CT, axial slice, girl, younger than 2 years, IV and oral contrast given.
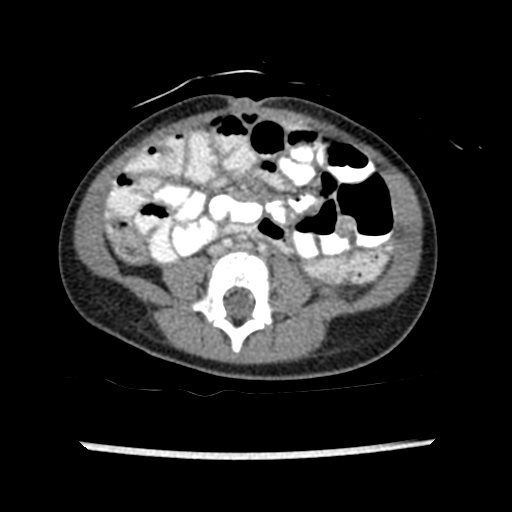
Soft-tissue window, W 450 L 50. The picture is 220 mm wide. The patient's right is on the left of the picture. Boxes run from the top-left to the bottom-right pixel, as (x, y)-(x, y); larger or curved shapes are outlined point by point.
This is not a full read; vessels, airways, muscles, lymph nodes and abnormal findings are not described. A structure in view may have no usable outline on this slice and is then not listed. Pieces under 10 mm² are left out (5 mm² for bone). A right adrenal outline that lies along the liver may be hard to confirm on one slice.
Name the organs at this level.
Small intestine, large intestine and left kidney.
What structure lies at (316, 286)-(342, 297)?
Left kidney.
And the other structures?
- Small intestine: outline (236, 113) (261, 113) (320, 128) (370, 156) (390, 193) (391, 240) (379, 247) (299, 259) (294, 254) (288, 227) (270, 217) (263, 217) (224, 224) (215, 232) (213, 241) (191, 257) (174, 262) (151, 262) (148, 248) (137, 230) (124, 220) (113, 221) (104, 214) (112, 183) (136, 153) (154, 140)
- Large intestine: (106, 219)-(148, 264); outline (265, 218) (273, 219) (279, 222) (285, 228) (287, 239) (292, 249) (292, 253) (289, 256) (284, 256) (280, 250) (271, 242) (260, 237) (253, 235) (227, 235) (222, 230) (226, 224) (257, 223); (302, 246)-(391, 282)
- Bones: outline (235, 252) (253, 255) (264, 263) (267, 270) (267, 303) (271, 319) (269, 324) (249, 333) (241, 342) (238, 351) (233, 350) (232, 340) (223, 329) (215, 326) (202, 311) (193, 308) (194, 304) (207, 296) (216, 262) with a hole (233, 285) (248, 288) (255, 298) (253, 318) (237, 329) (224, 318) (226, 312) (222, 302) (225, 291)
- Skin surface: outline (200, 94) (223, 94) (251, 100) (295, 96) (316, 102) (376, 134) (415, 173) (427, 195) (435, 222) (437, 265) (431, 292) (419, 318) (388, 353) (352, 371) (315, 379) (230, 379) (161, 359) (129, 345) (95, 327) (72, 304) (60, 273) (58, 240) (66, 209) (80, 181) (102, 154) (143, 118) (168, 104)